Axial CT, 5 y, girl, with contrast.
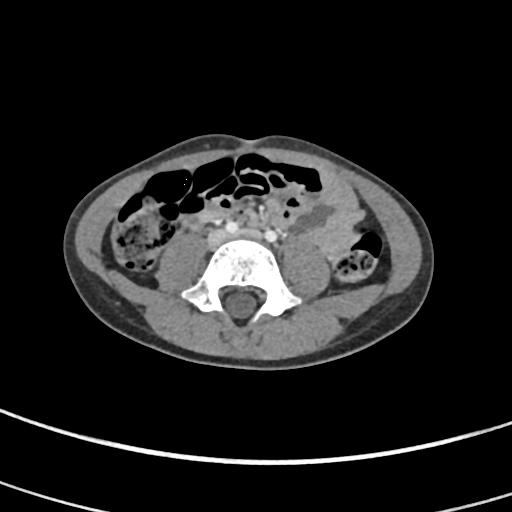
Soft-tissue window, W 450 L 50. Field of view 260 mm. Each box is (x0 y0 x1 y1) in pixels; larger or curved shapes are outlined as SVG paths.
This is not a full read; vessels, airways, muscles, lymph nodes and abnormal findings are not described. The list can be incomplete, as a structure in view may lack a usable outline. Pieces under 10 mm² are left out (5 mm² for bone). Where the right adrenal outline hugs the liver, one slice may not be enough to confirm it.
On this slice:
Small intestine at outline M246 151L257 152L272 160L311 164L343 178L354 190L364 210L363 217L355 225L358 237L343 252L328 255L311 239L272 225L261 197H251L247 205L256 212L262 228H242L235 220L221 216L210 221L203 232L179 233L180 203L193 187V167L220 156Z. Large intestine: outline M168 169H189L192 177L191 187L179 200L177 230L162 250L153 269L141 272L128 270L117 262L112 248L110 235L114 220L125 201L150 175Z; (332 227 383 283). Skeleton at outline M232 241L253 243L267 249L275 260L285 286L300 302L278 315L262 313L254 320L267 298V292L256 285L221 286L217 292L221 311H202L183 297L184 291L199 282L215 252L222 245Z. Outer skin contour at outline M208 134L247 139L289 136L305 140L354 162L403 195L424 221L433 249L429 289L416 313L395 332L350 355L306 367L273 370L220 367L173 357L129 339L95 316L76 291L64 259V234L75 207L92 189L118 172L174 144Z.